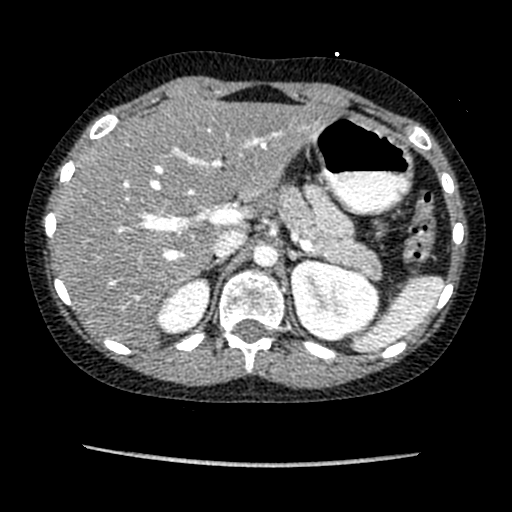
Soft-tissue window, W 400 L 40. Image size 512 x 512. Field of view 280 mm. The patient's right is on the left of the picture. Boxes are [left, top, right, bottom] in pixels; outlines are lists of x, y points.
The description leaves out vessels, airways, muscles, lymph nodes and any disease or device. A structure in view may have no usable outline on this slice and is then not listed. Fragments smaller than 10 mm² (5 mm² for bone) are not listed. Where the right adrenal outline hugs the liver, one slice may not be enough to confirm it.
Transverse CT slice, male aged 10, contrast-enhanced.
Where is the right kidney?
Outline 192,280 204,280 209,287 206,309 197,323 187,331 177,334 167,333 158,325 158,310 168,296.
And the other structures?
Liver: outline 182,99 326,105 342,111 314,129 294,152 269,204 247,213 229,228 216,241 210,261 163,294 153,318 161,342 152,348 139,348 98,336 77,312 53,258 58,200 88,146 120,124
Right adrenal gland: [204, 257, 224, 271]
Spinal canal: outline 243,322 255,322 261,325 263,328 262,334 253,341 247,341 241,338 237,334 235,328 238,324
Pancreas: outline 285,185 293,186 300,192 315,222 322,230 358,242 368,248 381,264 380,279 373,280 353,268 324,258 314,250 308,238 294,235 284,222 278,208 278,192
Left adrenal gland: [287, 248, 301, 261]
Left kidney: outline 310,260 359,274 374,286 378,296 377,309 364,327 336,340 322,339 304,327 295,308 291,277 300,262
Small intestine: outline 306,182 314,183 322,187 335,204 351,218 355,225 356,236 354,238 333,233 320,226 302,188 303,184; [373, 218, 388, 231]
Stomach: outline 339,117 350,118 390,136 411,155 414,169 407,192 381,213 360,215 346,209 334,197 324,177 314,139 326,123
Spleen: outline 425,275 438,276 443,282 443,287 426,316 398,339 384,347 372,351 354,349 352,347 353,341 384,315 397,293 415,278
Large intestine: outline 423,188 430,189 434,194 433,207 436,217 435,238 427,259 420,266 414,268 410,265 405,265 403,262 404,246 418,194
Bones: [45, 213, 56, 236]; [54, 279, 70, 304]; [60, 161, 74, 181]; outline 107,115 112,115 117,119 115,125 101,137 91,138 90,130 94,124 98,120; [104, 340, 129, 354]; [176, 333, 203, 351]; outline 247,271 254,275 263,275 269,278 281,294 283,313 276,328 249,317 238,321 231,329 226,329 221,324 220,302 223,291; outline 227,334 235,335 247,344 254,343 262,338 266,338 270,341 270,346 266,350 258,349 255,352 253,364 249,371 246,368 245,355 243,351 238,347 231,347 229,345 226,336; [305, 342, 334, 358]; [382, 342, 405, 357]; [409, 127, 431, 149]; [437, 284, 452, 308]; [441, 173, 454, 193]; [453, 223, 463, 243]
Skin surface: outline 187,51 226,52 256,58 334,57 360,62 405,84 434,113 465,162 479,192 485,221 485,243 471,305 450,344 421,374 392,389 347,399 305,403 203,403 148,397 110,387 81,370 57,345 36,303 24,248 26,213 38,174 68,128 113,82 152,59